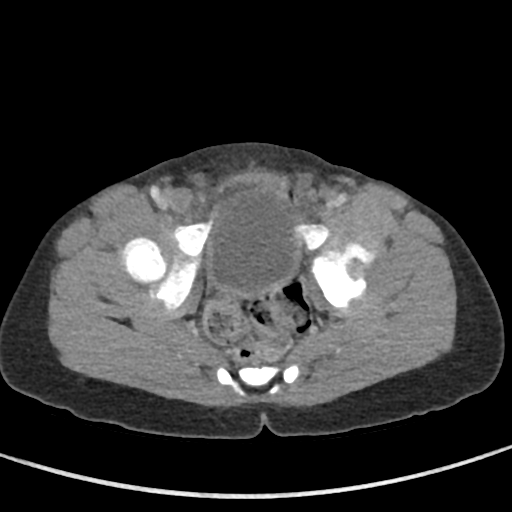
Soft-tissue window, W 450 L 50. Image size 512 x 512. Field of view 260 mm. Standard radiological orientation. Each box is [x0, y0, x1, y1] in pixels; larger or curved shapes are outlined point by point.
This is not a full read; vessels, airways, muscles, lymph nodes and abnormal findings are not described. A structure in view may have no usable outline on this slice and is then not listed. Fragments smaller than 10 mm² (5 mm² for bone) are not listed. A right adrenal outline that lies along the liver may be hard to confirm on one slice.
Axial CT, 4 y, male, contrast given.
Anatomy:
The small intestine is at outline 258,170 314,174 328,182 337,194 323,204 323,220 314,223 299,223 289,201 282,194 261,185 251,185 234,191 218,204 210,218 196,223 181,221 162,195 162,188 167,184 195,190 206,187 219,175. The large intestine is at outline 299,272 301,272 305,281 313,308 314,324 306,336 289,341 257,323 248,310 247,302 283,285. The urinary bladder is at outline 251,187 270,190 286,200 297,229 300,256 289,279 259,295 245,297 221,291 209,283 206,250 212,219 220,205 231,195. Rectum at outline 214,294 224,294 239,299 258,326 283,338 289,344 285,355 272,364 238,364 221,351 210,341 203,328 204,304. Right femoral head at outline 138,236 146,237 156,242 165,261 165,274 162,278 155,282 146,284 137,283 130,277 124,267 122,260 124,246 128,241. Left femoral head at outline 352,239 355,239 373,252 375,255 373,265 365,273 356,270 347,264 343,259 344,248 347,243. Other bones: outline 194,261 196,262 195,273 188,293 179,305 172,308 167,307 165,302 156,296 160,286 167,279 173,270 174,266 177,265 181,268 185,264; outline 196,224 208,225 209,230 201,250 197,255 192,256 185,253 179,247 178,241 175,237 175,232 180,227 191,226; [217, 368, 239, 390]; outline 263,367 276,369 275,373 264,383 254,385 246,382 240,375 240,371 244,368; [284, 366, 298, 382]; outline 301,226 314,226 318,230 324,228 327,231 327,236 322,243 317,247 311,249 308,246 304,235 299,229; outline 329,252 338,252 342,256 342,259 346,264 346,271 353,280 361,278 365,282 365,287 361,294 350,299 345,307 336,307 328,301 312,270 315,259 325,256. Outer skin contour at outline 231,142 264,142 311,152 389,182 443,216 470,249 499,307 505,351 499,371 491,383 475,395 445,409 334,435 279,436 264,425 259,434 248,439 186,440 142,435 81,419 31,399 1,381 1,310 52,223 81,198 106,184 182,154.